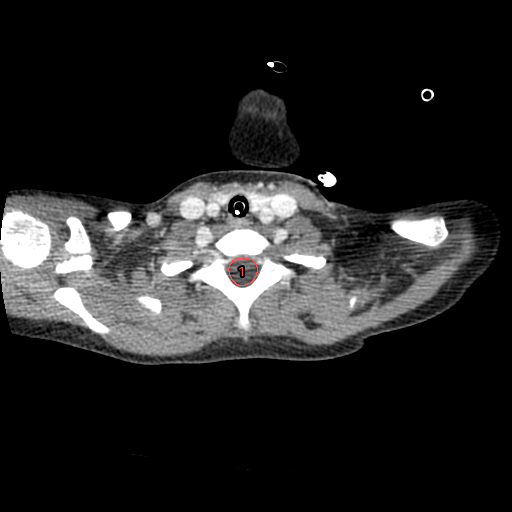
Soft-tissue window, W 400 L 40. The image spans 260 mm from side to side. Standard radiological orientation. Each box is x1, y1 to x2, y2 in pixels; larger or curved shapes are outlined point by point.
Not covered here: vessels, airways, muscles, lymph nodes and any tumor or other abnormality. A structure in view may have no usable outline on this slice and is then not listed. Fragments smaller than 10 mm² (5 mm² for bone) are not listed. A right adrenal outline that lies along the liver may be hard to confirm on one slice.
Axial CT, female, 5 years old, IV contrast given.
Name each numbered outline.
1: vertebral canal
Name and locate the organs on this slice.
Vertebral canal: x1=228 y1=257 x2=257 y2=285
Esophagus: x1=230 y1=219 x2=247 y2=225
Bone: x1=1 y1=211 x2=50 y2=268; outline [64, 287, 73, 288, 76, 291, 83, 307, 94, 319, 108, 329, 106, 332, 98, 332, 92, 329, 77, 313, 60, 303, 55, 298, 54, 295, 56, 291, 59, 288]; outline [70, 217, 78, 219, 83, 227, 90, 247, 90, 250, 87, 254, 91, 257, 92, 263, 88, 270, 73, 270, 62, 273, 56, 271, 56, 267, 59, 263, 60, 264, 64, 261, 68, 261, 72, 257, 82, 255, 81, 253, 71, 253, 65, 248, 65, 244, 71, 236, 71, 230, 67, 223, 67, 220]; x1=108 y1=212 x2=130 y2=230; x1=140 y1=296 x2=161 y2=312; x1=161 y1=260 x2=191 y2=276; outline [266, 260, 283, 266, 290, 274, 284, 274, 251, 303, 248, 308, 247, 323, 245, 325, 240, 322, 240, 311, 238, 307, 221, 290, 201, 279, 192, 279, 193, 275, 203, 267, 209, 266, 215, 262, 223, 266, 229, 280, 235, 286, 244, 288, 254, 282]; x1=216 y1=229 x2=267 y2=256; outline [295, 253, 300, 255, 322, 257, 325, 260, 325, 263, 322, 267, 315, 268, 286, 259, 286, 256]; x1=394 y1=219 x2=447 y2=245
Body surface (skin): outline [256, 90, 269, 92, 283, 103, 301, 148, 295, 172, 315, 183, 328, 200, 373, 211, 394, 211, 446, 200, 473, 200, 488, 207, 499, 224, 499, 245, 486, 270, 450, 307, 434, 317, 377, 335, 345, 355, 317, 361, 256, 358, 145, 365, 28, 337, 12, 326, 1, 304, 0, 229, 1, 207, 15, 192, 35, 188, 144, 202, 202, 174, 244, 170, 246, 166, 229, 154, 226, 134, 240, 99]